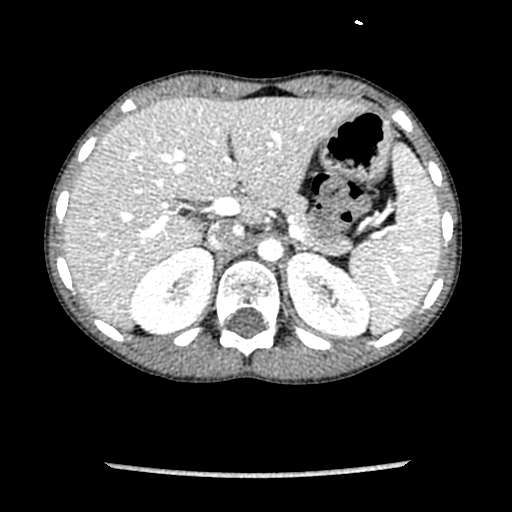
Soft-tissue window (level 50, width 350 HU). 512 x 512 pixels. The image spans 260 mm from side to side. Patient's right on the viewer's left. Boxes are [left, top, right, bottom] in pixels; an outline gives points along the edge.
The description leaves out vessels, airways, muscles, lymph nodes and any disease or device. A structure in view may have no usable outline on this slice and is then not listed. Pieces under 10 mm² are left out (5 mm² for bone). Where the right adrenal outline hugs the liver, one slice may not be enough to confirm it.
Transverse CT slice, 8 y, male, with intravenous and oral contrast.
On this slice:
Spinal canal: [234, 308, 262, 337]
Liver: outline 281,96 357,97 367,103 349,109 333,122 315,144 288,200 279,208 266,211 259,219 249,219 239,198 232,194 209,199 183,199 177,211 196,221 201,227 201,234 151,263 139,274 126,300 128,326 100,314 83,294 72,271 65,244 65,225 78,179 108,135 125,119 155,102 188,97 247,100
Spleen: outline 400,142 422,169 435,198 439,227 436,266 431,283 408,314 389,330 374,334 369,328 370,300 352,273 351,255 360,244 383,235 397,223 398,188 393,170 393,151
Stomach: outline 361,108 377,110 394,130 391,155 385,172 374,182 338,175 326,168 319,157 318,142 323,136 346,114
Pancreas: outline 294,196 298,196 303,200 306,228 307,231 313,237 321,240 330,241 349,239 352,243 351,248 342,253 329,253 312,249 306,246 303,242 303,237 299,228 283,211 284,207
Large intestine: outline 318,171 344,182 364,186 375,194 366,212 344,235 324,236 312,227 309,215 309,183
Right kidney: outline 189,248 206,250 213,258 209,292 202,310 191,323 174,332 159,334 144,329 131,315 131,295 136,285 149,269
Left kidney: outline 299,254 316,254 355,281 368,307 365,327 361,332 347,337 329,335 310,326 299,316 288,279 290,259
Skeleton: [56, 192, 69, 220]; [57, 258, 71, 287]; [78, 138, 95, 160]; [95, 320, 122, 340]; [122, 100, 134, 111]; [175, 328, 197, 345]; outline 244,261 255,262 273,274 277,282 279,300 271,346 257,347 248,353 236,347 222,345 221,337 225,332 233,332 244,339 250,339 261,332 268,331 272,326 254,307 241,306 223,319 219,318 216,307 218,290 223,276 232,265; [298, 329, 329, 349]; [373, 329, 401, 347]; [392, 110, 411, 131]; [424, 280, 442, 307]; [428, 162, 441, 184]; [442, 212, 452, 239]
Outer skin contour: outline 321,69 355,74 403,101 433,140 451,174 461,212 461,260 451,297 429,330 399,354 361,373 336,381 305,385 255,379 210,383 174,381 125,363 88,337 56,297 44,257 44,223 50,192 64,160 87,127 130,88 179,71 212,70 250,77 272,77